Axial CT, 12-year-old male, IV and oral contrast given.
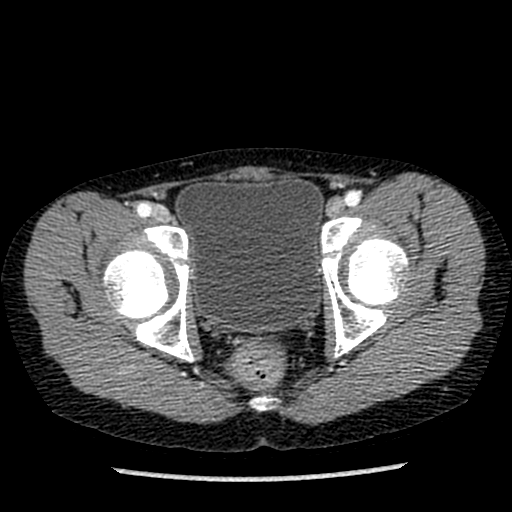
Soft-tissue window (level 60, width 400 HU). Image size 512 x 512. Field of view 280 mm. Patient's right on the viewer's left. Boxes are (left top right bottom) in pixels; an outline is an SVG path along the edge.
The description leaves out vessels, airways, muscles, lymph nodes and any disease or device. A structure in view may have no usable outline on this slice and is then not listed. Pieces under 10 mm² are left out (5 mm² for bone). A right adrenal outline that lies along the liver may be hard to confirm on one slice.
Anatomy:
| Label | Position |
|---|---|
| Bladder | outline M290 179L314 184L322 196L316 239L320 285L318 304L296 323L274 329L242 330L208 317L200 311L194 299L192 241L176 210L178 196L186 187L201 182L255 184Z |
| Rectum | outline M261 338L275 340L283 346L286 355V365L276 387L260 392H251L236 384L229 377L225 370V364L228 355L235 348L249 340Z |
| Head of the right femur | outline M128 252H144L156 260L161 269L167 293L166 300L159 309L139 317L124 315L118 311L109 299L105 288V275L110 263L118 256Z |
| Head of the left femur | outline M371 240H383L396 245L406 260V275L401 289L392 299L380 303L369 302L355 295L350 290L348 281L350 261L354 251L364 242Z |
| Remaining bones | outline M161 225L178 227L187 236V258L177 257L173 260L180 265L185 264L189 270L185 321L192 361L145 344L137 339L135 332L137 328L170 309L179 293V280L173 262L166 253L147 238L144 231L146 228Z; (248 393 283 413); outline M340 217H357L361 220L359 226L341 248L337 268V280L341 290L351 302L371 314L384 317L385 321L346 353L335 356L333 348L336 344V333L333 310L322 269V260L326 257L334 258L339 251L335 249L324 253L321 233L322 227L327 222Z |
| Body surface (skin) | outline M250 147L303 148L407 162L458 186L488 210L510 245V298L489 359L474 388L460 405L414 427L356 443L321 449H260L243 453H204L136 443L77 425L50 407L26 368L1 298V259L19 228L48 202L87 180L193 154Z |